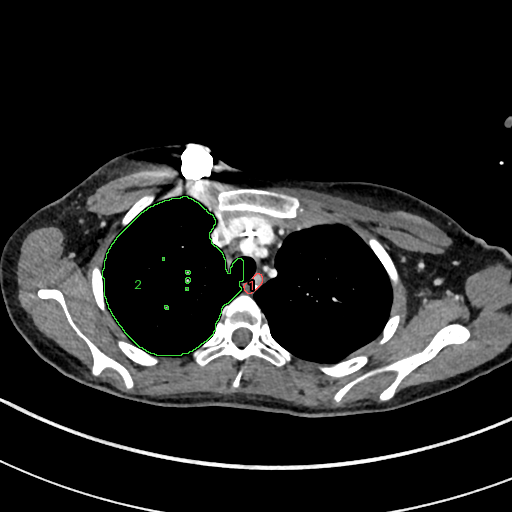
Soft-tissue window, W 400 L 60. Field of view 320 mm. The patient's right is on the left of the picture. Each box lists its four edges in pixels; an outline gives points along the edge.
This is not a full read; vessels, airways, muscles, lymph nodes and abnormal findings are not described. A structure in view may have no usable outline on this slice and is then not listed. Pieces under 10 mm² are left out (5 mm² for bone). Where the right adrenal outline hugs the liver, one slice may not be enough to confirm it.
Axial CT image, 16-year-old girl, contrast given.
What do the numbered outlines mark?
1: esophagus
2: right lung
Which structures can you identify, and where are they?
Spinal canal: left=232, top=327, right=252, bottom=347
Right lung: outline (182, 196) (198, 202) (213, 215) (215, 224) (209, 233) (211, 242) (222, 252) (228, 273) (237, 258) (243, 260) (243, 280) (239, 282) (241, 290) (222, 307) (215, 330) (206, 341) (181, 355) (156, 355) (139, 347) (112, 315) (104, 296) (102, 270) (111, 244) (141, 212) (164, 200)
Left lung: outline (337, 225) (355, 233) (380, 262) (391, 287) (391, 305) (385, 324) (370, 341) (336, 361) (312, 361) (290, 352) (272, 336) (266, 315) (258, 304) (258, 291) (278, 274) (276, 255) (292, 233) (315, 226)
Thymus: outline (222, 211) (256, 212) (269, 215) (277, 219) (285, 220) (286, 223) (285, 225) (272, 224) (261, 216) (250, 214) (223, 218) (221, 213)
Esophagus: left=243, top=273, right=262, bottom=293
Bones: outline (40, 289) (55, 289) (61, 292) (67, 312) (74, 325) (104, 355) (125, 368) (132, 381) (131, 387) (129, 388) (126, 386) (121, 374) (112, 367) (107, 366) (98, 374) (93, 373) (93, 356) (86, 341) (78, 334) (68, 321) (61, 304) (53, 298) (41, 298) (37, 294); left=92, top=268, right=103, bottom=309; outline (119, 342) (125, 342) (143, 351) (156, 360) (156, 362) (152, 365) (143, 365) (135, 362) (123, 352) (119, 346); outline (144, 197) (151, 197) (152, 200) (128, 222) (124, 223) (123, 220) (126, 214) (139, 200); outline (240, 296) (248, 296) (254, 302) (261, 315) (259, 326) (266, 324) (274, 341) (288, 353) (289, 359) (281, 365) (276, 365) (253, 354) (242, 359) (230, 354) (222, 354) (204, 365) (196, 360) (195, 354) (210, 347) (204, 345) (214, 335) (218, 324) (225, 322) (224, 309) with a hole (242, 326) (250, 329) (253, 335) (252, 340) (246, 347) (240, 350) (231, 341) (231, 333); left=216, top=189, right=298, bottom=217; left=233, top=373, right=241, bottom=386; outline (359, 356) (365, 357) (366, 362) (357, 370) (346, 375) (332, 376) (322, 370) (322, 368) (333, 367) (344, 361); outline (371, 372) (373, 373) (357, 381) (342, 396) (339, 401) (335, 399) (335, 395) (343, 387) (350, 382); outline (371, 240) (375, 240) (388, 255) (397, 275) (397, 278) (395, 280) (390, 276) (386, 268) (371, 247); outline (452, 324) (457, 324) (464, 327) (469, 332) (469, 337) (463, 343) (445, 345) (431, 359) (418, 365) (403, 377) (395, 388) (391, 397) (387, 399) (381, 399) (380, 395) (395, 381) (398, 375) (396, 370) (384, 368) (399, 360) (423, 351) (442, 328); outline (394, 316) (399, 317) (397, 327) (391, 337) (387, 341) (381, 343) (384, 336) (384, 329) (386, 324)
Skin surface: outline (192, 144) (206, 148) (224, 164) (249, 172) (323, 183) (344, 180) (370, 182) (400, 190) (440, 210) (474, 236) (510, 251) (510, 363) (462, 387) (406, 407) (381, 413) (315, 419) (235, 407) (157, 407) (103, 393) (57, 371) (20, 334) (1, 303) (1, 246) (33, 214) (116, 157) (142, 148) (180, 148)